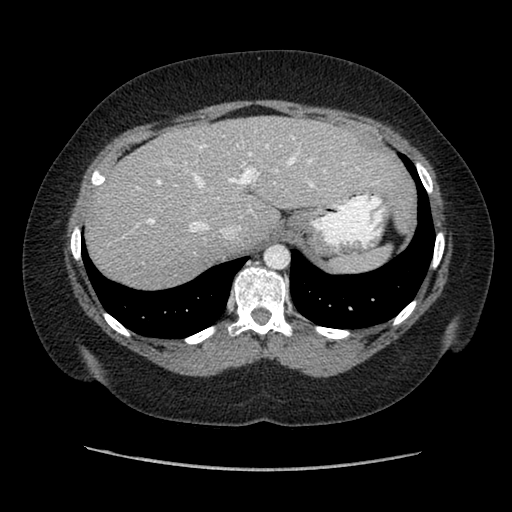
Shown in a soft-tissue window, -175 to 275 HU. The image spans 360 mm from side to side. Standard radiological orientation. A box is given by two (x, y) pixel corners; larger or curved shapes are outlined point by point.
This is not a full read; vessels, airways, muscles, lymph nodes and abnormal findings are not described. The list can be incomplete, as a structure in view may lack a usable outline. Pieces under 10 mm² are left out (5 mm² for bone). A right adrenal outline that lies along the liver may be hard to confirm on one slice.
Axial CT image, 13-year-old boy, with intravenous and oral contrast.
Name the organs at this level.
Right lung, liver, spinal canal, stomach, left lung and spleen.
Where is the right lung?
Outline (84, 252) (104, 278) (141, 292) (177, 288) (215, 266) (240, 258) (244, 261) (231, 279) (223, 310) (210, 325) (184, 337) (155, 337) (132, 330) (106, 310) (86, 270).
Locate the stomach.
Outline (368, 189) (380, 192) (387, 204) (387, 219) (381, 239) (371, 249) (346, 253) (316, 253) (309, 248) (306, 235) (288, 225) (291, 215) (299, 210) (316, 207) (352, 192).
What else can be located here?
Liver: outline (264, 115) (332, 124) (363, 144) (391, 155) (413, 188) (414, 209) (409, 228) (400, 233) (386, 196) (374, 187) (364, 187) (316, 205) (281, 209) (278, 223) (258, 243) (218, 259) (192, 278) (172, 286) (137, 288) (110, 278) (98, 268) (87, 248) (87, 217) (94, 195) (117, 162) (171, 130)
Spinal canal: outline (257, 308) (264, 308) (269, 312) (269, 319) (263, 324) (256, 323) (252, 319) (252, 312)
Left lung: outline (405, 160) (412, 164) (427, 195) (434, 235) (427, 270) (412, 299) (392, 317) (363, 327) (328, 327) (309, 319) (298, 310) (290, 291) (292, 252) (298, 252) (329, 276) (372, 272) (401, 254) (410, 245) (418, 227) (418, 187)
Spleen: outline (388, 243) (392, 245) (392, 250) (388, 258) (382, 264) (367, 271) (344, 273) (332, 269) (329, 267) (327, 263) (330, 258) (335, 256) (359, 254) (378, 248)
Bones: outline (76, 228) (79, 231) (80, 243) (79, 256) (77, 258) (74, 256) (71, 248) (72, 234); (92, 171)-(104, 185); outline (105, 314) (108, 314) (116, 320) (129, 334) (125, 335) (114, 329) (106, 321) (104, 316); outline (211, 327) (213, 328) (213, 332) (200, 342) (190, 344) (186, 341) (186, 339) (190, 336); outline (250, 268) (259, 268) (265, 272) (275, 274) (285, 284) (286, 296) (282, 304) (283, 319) (290, 327) (289, 335) (273, 329) (261, 334) (250, 328) (236, 333) (242, 326) (232, 325) (239, 319) (234, 288) (239, 275) with a hole (259, 304) (271, 312) (269, 320) (261, 326) (250, 315) (250, 312); outline (317, 327) (344, 330) (348, 332) (348, 334) (343, 338) (329, 338) (318, 332) (316, 329); outline (412, 302) (415, 302) (415, 305) (409, 315) (399, 323) (395, 324) (394, 320) (396, 317); outline (417, 164) (419, 164) (425, 169) (431, 179) (432, 186) (430, 192) (426, 189) (422, 182) (416, 165); outline (440, 233) (443, 237) (443, 250) (438, 263) (434, 266) (434, 247) (436, 238)
Skin surface: outline (254, 50) (301, 50) (325, 54) (365, 66) (397, 84) (419, 105) (463, 159) (477, 183) (491, 222) (491, 276) (481, 313) (469, 337) (404, 397) (379, 411) (338, 425) (298, 429) (254, 423) (218, 428) (171, 423) (146, 415) (130, 408) (100, 385) (74, 377) (59, 367) (42, 345) (26, 302) (22, 252) (30, 212) (49, 168) (86, 117) (121, 85) (155, 68) (199, 56)